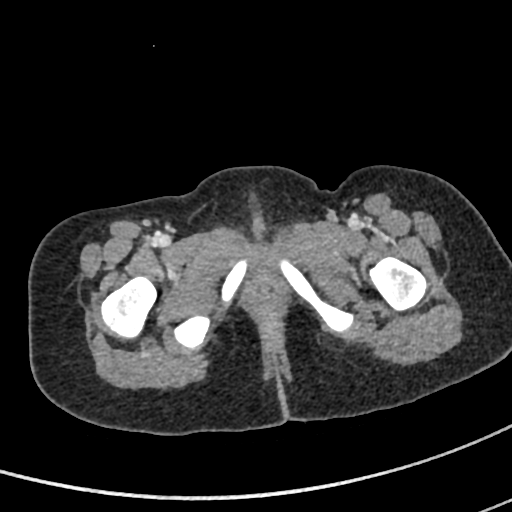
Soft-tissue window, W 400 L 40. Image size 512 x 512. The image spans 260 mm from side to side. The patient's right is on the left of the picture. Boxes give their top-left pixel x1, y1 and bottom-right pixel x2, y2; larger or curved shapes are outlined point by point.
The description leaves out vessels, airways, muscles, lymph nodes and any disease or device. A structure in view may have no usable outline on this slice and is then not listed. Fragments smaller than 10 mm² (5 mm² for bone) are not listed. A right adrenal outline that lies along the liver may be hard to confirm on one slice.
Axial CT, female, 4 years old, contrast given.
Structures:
- Rectum: x1=257 y1=280 x2=277 y2=300
- Right proximal femur: x1=101 y1=276 x2=156 y2=337
- Left proximal femur: x1=370 y1=256 x2=426 y2=311
- Other bones: x1=174 y1=316 x2=209 y2=348; outline [240, 261, 244, 261, 246, 264, 245, 272, 232, 296, 228, 300, 225, 300, 222, 297, 223, 285, 228, 274, 234, 266]; outline [282, 261, 288, 262, 303, 276, 316, 296, 322, 302, 350, 314, 352, 316, 351, 323, 341, 331, 331, 328, 313, 305, 303, 297, 289, 282, 282, 271]
- Skin surface: outline [253, 165, 287, 168, 325, 186, 334, 185, 361, 168, 391, 165, 427, 172, 454, 186, 478, 210, 510, 253, 510, 356, 465, 381, 406, 405, 356, 417, 290, 423, 255, 431, 172, 437, 131, 433, 87, 423, 55, 405, 34, 379, 28, 346, 28, 275, 44, 236, 59, 222, 80, 212, 179, 194, 221, 170]